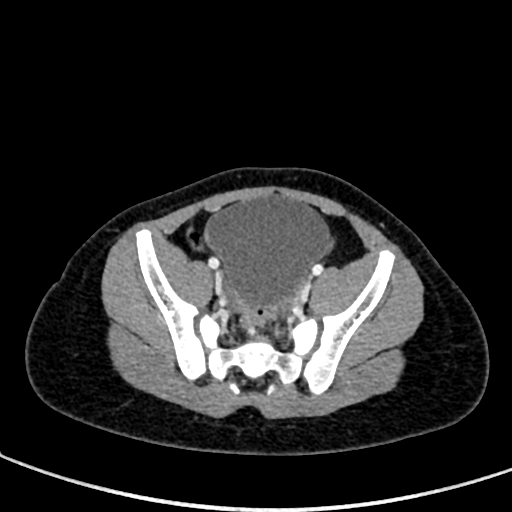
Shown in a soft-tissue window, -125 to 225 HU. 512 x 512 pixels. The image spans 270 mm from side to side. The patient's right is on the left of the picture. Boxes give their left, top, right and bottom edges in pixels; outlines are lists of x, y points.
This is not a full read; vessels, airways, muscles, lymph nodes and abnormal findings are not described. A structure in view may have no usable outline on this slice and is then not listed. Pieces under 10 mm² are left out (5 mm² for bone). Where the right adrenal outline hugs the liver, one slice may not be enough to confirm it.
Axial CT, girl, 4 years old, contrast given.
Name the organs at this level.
Small intestine, large intestine and urinary bladder.
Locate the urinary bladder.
Outline (270, 196) (291, 198) (314, 210) (327, 227) (328, 242) (323, 255) (312, 264) (301, 285) (290, 296) (265, 306) (248, 306) (230, 282) (226, 267) (212, 245) (208, 226) (211, 218) (223, 210).
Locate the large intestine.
At left=242, top=308, right=272, bottom=328.
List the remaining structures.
- Small intestine: left=187, top=226, right=204, bottom=252
- Skeleton: outline (143, 229) (150, 233) (156, 259) (170, 287) (180, 299) (194, 306) (198, 312) (192, 319) (193, 332) (203, 350) (205, 370) (195, 378) (187, 377) (182, 371) (168, 326) (141, 271) (136, 234); outline (206, 315) (219, 328) (214, 348) (224, 351) (235, 350) (251, 343) (264, 343) (277, 352) (297, 356) (292, 331) (299, 324) (310, 319) (316, 323) (317, 330) (313, 344) (307, 352) (300, 356) (301, 367) (298, 375) (288, 383) (283, 382) (275, 369) (268, 369) (253, 377) (246, 374) (236, 364) (228, 366) (223, 377) (218, 378) (211, 372) (208, 364) (213, 349) (205, 344) (200, 331) (200, 321); outline (384, 250) (393, 254) (394, 258) (383, 293) (348, 340) (329, 385) (323, 391) (315, 393) (310, 388) (304, 370) (320, 347) (324, 330) (323, 318) (345, 311) (357, 299) (375, 271) (380, 252)
- Outer skin contour: outline (256, 166) (310, 168) (342, 178) (386, 207) (424, 243) (468, 298) (487, 341) (489, 371) (485, 390) (465, 418) (445, 431) (379, 449) (325, 457) (260, 459) (185, 453) (123, 440) (73, 423) (39, 398) (25, 367) (28, 328) (42, 298) (82, 243) (108, 220) (139, 202) (217, 172)